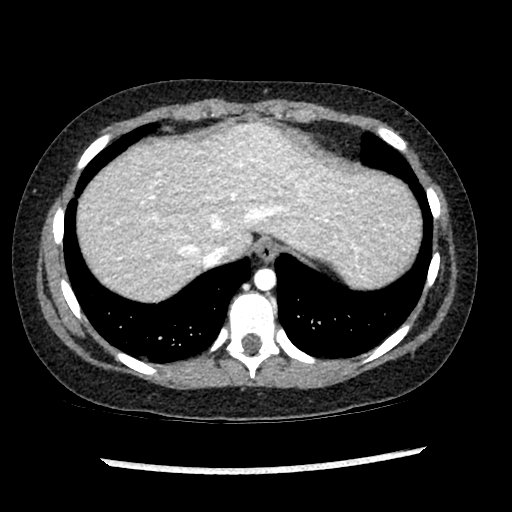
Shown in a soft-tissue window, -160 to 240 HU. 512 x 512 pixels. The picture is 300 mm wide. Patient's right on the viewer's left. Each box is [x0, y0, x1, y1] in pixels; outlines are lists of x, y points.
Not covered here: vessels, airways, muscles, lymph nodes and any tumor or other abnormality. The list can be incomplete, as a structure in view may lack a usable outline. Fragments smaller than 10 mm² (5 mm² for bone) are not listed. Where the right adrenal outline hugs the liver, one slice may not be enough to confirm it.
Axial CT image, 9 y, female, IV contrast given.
Anatomy:
[{"structure": "vertebral canal", "location": ["outline 248,333 255,333 259,335 261,339 261,345 259,349 255,351 247,351 244,349 242,345 242,338 245,334"]},
{"structure": "right lung", "location": ["outline 72,201 76,202 73,217 75,239 87,271 102,288 124,300 157,306 171,300 203,274 248,260 249,276 232,293 223,322 215,338 205,348 184,357 153,361 149,350 133,355 100,334 82,308 66,268 64,219", "outline 148,125 153,125 154,127 150,131 144,133 138,139 130,143 122,151 120,151 114,157 112,157 104,165 102,165 92,175 78,193 78,181 82,173 86,169 86,167 103,150 105,150 129,132"], "area": "area 38.0 cm²"},
{"structure": "left lung", "location": ["outline 366,133 376,136 394,150 417,179 431,215 431,255 413,308 372,347 347,357 311,355 292,342 280,322 276,260 286,254 334,284 350,292 365,294 385,290 403,278 414,267 424,239 424,214 409,183 391,171 362,160 362,137"], "area": "area 38.8 cm²"},
{"structure": "heart", "location": ["outline 305,132 323,134 331,138 339,146 342,154 339,157 329,159 316,155 309,151 300,143 298,139 300,135"], "area": "area 2.7 cm²"},
{"structure": "esophagus", "location": ["outline 265,241 271,241 275,243 277,246 276,255 269,262 261,259 256,253 256,248"], "area": "area 1.2 cm²"},
{"structure": "liver", "location": ["outline 248,122 279,130 305,154 328,166 347,171 373,170 399,180 413,196 420,213 420,240 410,265 381,286 357,289 350,286 328,262 272,235 252,231 251,243 242,255 202,271 161,300 145,302 131,299 103,283 84,258 77,230 80,199 93,179 118,156 141,142 202,139"], "area": "area 139.9 cm²"},
{"structure": "bone", "location": ["outline 59,209 63,213 63,234 61,240 57,243 53,236 53,218", "outline 62,280 65,281 70,287 77,301 79,307 79,317 76,316 70,309 63,296 61,290", "outline 103,136 108,137 105,145 82,167 79,167 78,164 84,152 91,144", "outline 118,354 125,354 144,363 155,371 151,374 139,372 121,361 118,357", "[212, 329, 227, 350]", "outline 247,294 262,296 271,305 274,326 273,342 278,349 276,354 271,353 258,364 253,377 250,376 248,367 234,357 227,349 232,340 230,327 232,306 240,296 with a hole 249,332 254,332 261,337 260,354 256,357 247,357 241,352 243,350 241,338", "outline 279,330 282,330 289,341 301,352 312,358 313,361 311,363 306,363 291,357 276,339 276,334", "outline 405,326 408,327 406,333 394,346 381,355 371,360 365,361 390,336", "outline 382,128 389,130 398,136 403,141 405,147 403,149 400,149 386,141 379,132", "[427, 188, 440, 217]", "[428, 253, 439, 284]"]},
{"structure": "body surface (skin)", "location": ["outline 189,78 324,82 354,86 397,103 435,139 455,169 469,200 477,237 477,276 471,308 461,334 446,360 424,383 400,397 328,417 273,423 181,421 152,413 111,409 86,401 70,391 41,361 26,335 12,274 14,225 32,172 61,131 97,102 134,86"]}]